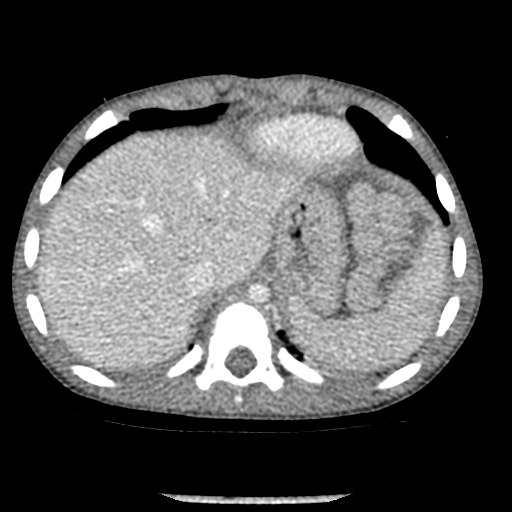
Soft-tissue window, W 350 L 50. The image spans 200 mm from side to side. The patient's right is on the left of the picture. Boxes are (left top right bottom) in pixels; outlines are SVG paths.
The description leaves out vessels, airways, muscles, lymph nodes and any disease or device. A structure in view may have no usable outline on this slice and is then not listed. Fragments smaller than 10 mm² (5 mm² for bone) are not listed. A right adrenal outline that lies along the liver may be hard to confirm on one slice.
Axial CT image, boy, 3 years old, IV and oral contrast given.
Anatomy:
Spinal canal at (226 346 255 375). The right lung is at outline M213 106H221L222 109L209 120L163 127L134 128L88 159L69 176H66L71 163L86 145L107 130L123 122L128 123L131 120V116L136 112L152 109L171 112H190Z. Left lung at outline M353 108H358L370 114L412 149L433 179L437 206L411 176H406L370 158L366 150V142L348 118V111Z. Heart: outline M275 109L316 110L343 117L361 143L360 158L341 173L313 175L276 165L251 153L236 138L238 123L248 114Z. The liver is at outline M196 128L218 130L249 163L273 166L305 178L277 212L267 248L257 266L198 304L191 318L187 342L175 359L159 369L137 375H118L96 369L68 352L55 334L42 305L36 270L46 218L56 197L72 176L107 149L143 133Z. Spleen at outline M432 223L437 224L444 237L447 272L437 318L421 346L401 364L373 373L340 371L311 355L290 327L286 312L288 297L296 295L315 314L326 319L350 318L375 310L388 298L416 253L424 230Z. Stomach: outline M311 180L325 184L335 193L347 234L343 297L337 312L328 316L316 312L282 280L271 257L282 210Z. The small intestine is at outline M354 179L368 181L378 191L403 196L411 206L420 231L414 251L384 299L375 307L355 314L344 308L351 271L352 238L341 191L346 182Z. Bones at (24 229 39 266); (26 294 46 334); (40 168 62 203); (73 366 113 386); (86 111 117 138); (168 345 202 376); outline M241 302L254 308L265 321L266 336L271 346L270 359L282 379L281 386L272 390L262 381L238 385L218 379L206 389H202L198 386L196 378L203 372L208 361L209 344L214 334L216 320L228 307Z with a hole M239 344L247 346L257 359L255 368L241 379L233 376L223 364L229 350Z; (278 348 322 383); (379 363 419 388); (388 115 411 137); (436 174 455 211); (436 296 458 335); (452 237 466 277). The skin surface is at outline M293 73L341 80L392 100L415 119L434 145L465 207L482 267L479 307L459 349L432 380L399 403L376 412L331 420L285 423L200 420L121 409L68 389L43 366L28 345L16 318L11 290L12 261L20 221L32 187L49 158L84 117L118 96L201 75L272 76Z.